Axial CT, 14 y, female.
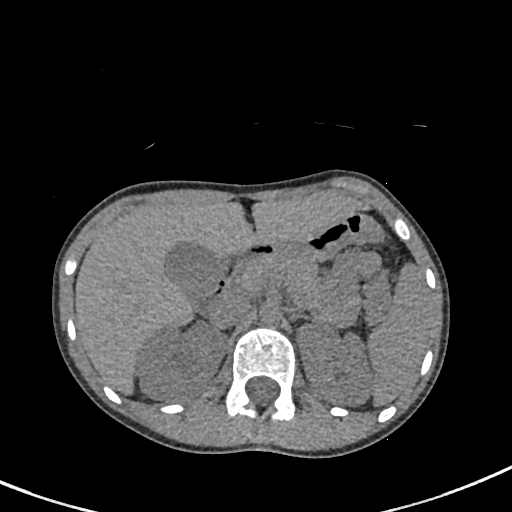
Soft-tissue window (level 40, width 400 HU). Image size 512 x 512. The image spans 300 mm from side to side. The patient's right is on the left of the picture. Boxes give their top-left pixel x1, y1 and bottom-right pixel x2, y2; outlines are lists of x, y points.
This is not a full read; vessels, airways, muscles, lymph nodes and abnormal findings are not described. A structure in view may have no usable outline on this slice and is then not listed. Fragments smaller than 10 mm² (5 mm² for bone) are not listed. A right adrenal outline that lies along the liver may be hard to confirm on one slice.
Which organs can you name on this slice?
Liver, right kidney, gallbladder, duodenum, pancreas, vertebral canal, stomach, left kidney, small bowel, large bowel and spleen.
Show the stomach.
Outline [355, 213, 365, 214, 373, 218, 383, 229, 384, 238, 370, 244, 348, 245, 333, 258, 321, 262, 299, 259, 286, 252, 284, 247, 286, 244, 310, 236].
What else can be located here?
Liver: outline [314, 193, 343, 194, 373, 208, 352, 211, 288, 241, 253, 241, 225, 255, 192, 239, 173, 241, 163, 252, 161, 270, 165, 280, 187, 297, 194, 317, 183, 325, 161, 327, 143, 340, 134, 358, 133, 393, 130, 396, 115, 390, 100, 376, 80, 338, 75, 305, 76, 281, 88, 250, 115, 219, 135, 207, 188, 210, 236, 202, 242, 205, 244, 217, 252, 225, 254, 233, 253, 204, 285, 202]
Right kidney: outline [201, 320, 206, 320, 225, 333, 228, 339, 213, 376, 194, 391, 176, 399, 159, 401, 146, 396, 135, 377, 136, 359, 143, 343, 158, 330, 179, 328, 184, 331]
Gallbladder: outline [179, 241, 201, 244, 213, 250, 219, 256, 220, 274, 213, 290, 209, 293, 192, 297, 178, 289, 167, 279, 163, 266, 164, 256, 168, 249]
Duodenum: outline [256, 243, 280, 244, 286, 254, 284, 256, 266, 255, 251, 259, 241, 272, 239, 280, 241, 290, 222, 298, 213, 308, 207, 319, 199, 314, 193, 308, 192, 300, 206, 296, 216, 288, 220, 279, 224, 258]
Pancreas: outline [263, 257, 293, 259, 318, 265, 313, 311, 305, 311, 298, 307, 285, 287, 277, 281, 268, 281, 259, 291, 255, 292, 246, 291, 242, 288, 241, 277, 245, 267, 252, 260]
Vertebral canal: x1=245 y1=376 x2=280 y2=404
Left kidney: outline [306, 323, 321, 324, 342, 338, 353, 332, 361, 339, 372, 376, 372, 389, 367, 401, 353, 406, 335, 405, 322, 400, 314, 393, 308, 383, 296, 340, 297, 329]
Small bowel: outline [351, 250, 374, 250, 380, 255, 382, 261, 378, 272, 359, 282, 360, 310, 357, 319, 345, 328, 315, 321, 321, 268, 323, 266, 331, 267, 333, 261, 340, 254]
Large bowel: x1=363 y1=268 x2=392 y2=327
Spleen: outline [408, 262, 417, 266, 425, 285, 428, 303, 426, 344, 419, 364, 403, 390, 389, 403, 375, 407, 374, 371, 368, 350, 368, 335, 385, 317, 402, 268]
Bone: x1=66 y1=261 x2=75 y2=274; x1=68 y1=320 x2=75 y2=339; x1=104 y1=387 x2=120 y2=403; x1=162 y1=405 x2=182 y2=413; outline [258, 329, 276, 329, 292, 347, 294, 365, 290, 393, 294, 410, 288, 420, 273, 417, 278, 411, 274, 404, 280, 395, 281, 388, 275, 379, 264, 374, 250, 377, 244, 385, 248, 402, 242, 407, 252, 410, 254, 415, 252, 417, 239, 412, 231, 415, 228, 411, 226, 401, 234, 380, 236, 345, 247, 333]; x1=331 y1=407 x2=347 y2=415; x1=378 y1=407 x2=395 y2=421; x1=395 y1=220 x2=409 y2=239; x1=421 y1=352 x2=432 y2=374; x1=426 y1=270 x2=435 y2=287
Body surface (skin): outline [334, 169, 359, 172, 381, 184, 421, 227, 445, 273, 449, 293, 445, 356, 432, 388, 405, 422, 371, 445, 333, 457, 305, 458, 265, 451, 194, 453, 167, 447, 140, 435, 115, 420, 92, 400, 62, 357, 52, 318, 52, 281, 58, 254, 72, 229, 88, 211, 112, 193, 142, 182, 198, 180, 257, 184]